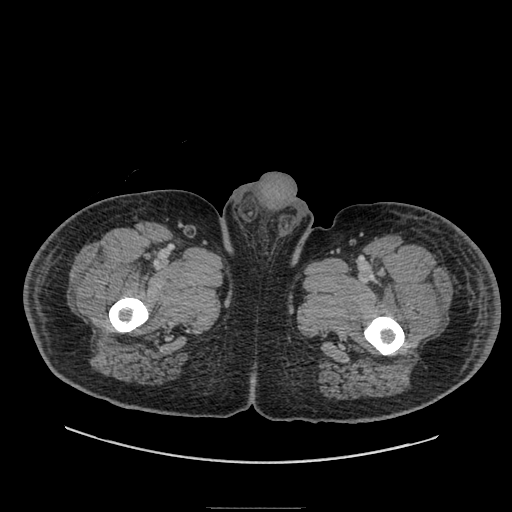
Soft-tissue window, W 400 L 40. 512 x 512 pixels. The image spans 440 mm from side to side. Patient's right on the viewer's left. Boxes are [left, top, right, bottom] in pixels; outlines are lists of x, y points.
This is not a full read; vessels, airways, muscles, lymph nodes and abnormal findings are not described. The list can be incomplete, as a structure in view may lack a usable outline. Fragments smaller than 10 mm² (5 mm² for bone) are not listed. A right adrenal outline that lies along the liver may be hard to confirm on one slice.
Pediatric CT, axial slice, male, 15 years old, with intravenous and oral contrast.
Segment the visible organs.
| Label | Position |
|---|---|
| Gonads (testes) | outline 252,182 254,182 252,187 248,191 245,191 240,202 236,203 232,197 233,192 239,187; outline 295,198 301,199 308,208 306,215 298,223 298,211 292,204 |
| Skeleton | [109, 297, 148, 332]; [364, 317, 404, 354] |
| Outer skin contour | outline 269,172 280,172 293,180 299,196 320,226 327,226 349,206 400,202 444,217 477,245 497,282 501,318 487,358 468,380 434,403 399,417 366,423 329,423 277,421 252,409 226,417 186,417 127,409 76,389 50,370 32,336 22,293 34,255 67,218 97,200 151,190 190,192 220,208 237,188 |